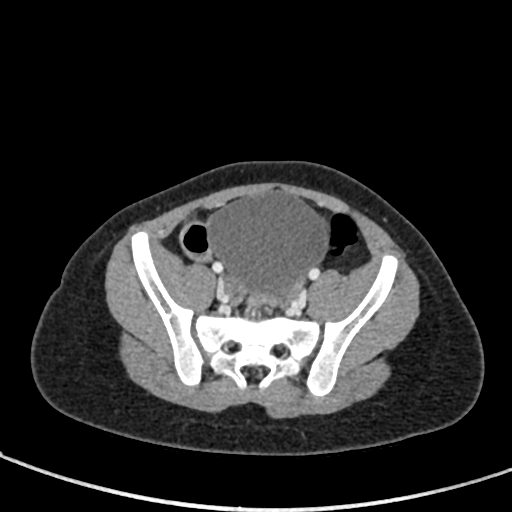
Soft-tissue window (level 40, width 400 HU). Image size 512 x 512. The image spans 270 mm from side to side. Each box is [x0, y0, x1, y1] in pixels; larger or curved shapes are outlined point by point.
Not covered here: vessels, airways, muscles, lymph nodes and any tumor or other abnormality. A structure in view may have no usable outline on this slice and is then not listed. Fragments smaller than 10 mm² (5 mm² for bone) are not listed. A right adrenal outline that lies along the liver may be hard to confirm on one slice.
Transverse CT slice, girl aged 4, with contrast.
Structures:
| Label | Position |
|---|---|
| Small bowel | [180, 222, 212, 262] |
| Large bowel | [182, 211, 197, 223]; [246, 293, 278, 307]; [328, 212, 358, 257] |
| Bladder | outline 265,191 282,191 297,197 319,218 327,236 323,256 292,288 277,295 258,293 243,283 215,251 209,232 210,218 216,212 |
| Bone | outline 138,232 144,232 147,235 155,270 168,295 180,307 193,312 190,335 202,359 199,380 195,384 188,385 180,378 166,327 135,267 132,236; outline 200,316 240,318 255,323 286,318 314,322 319,332 310,352 295,360 298,364 296,372 285,373 261,387 260,383 271,369 263,363 247,363 239,368 245,380 245,386 240,387 230,375 218,372 211,364 216,353 207,351 200,341 196,329 with a hole 228,339 242,344 242,349 232,356 219,349 with a hole 280,342 285,343 292,352 283,361 269,354 271,346; outline 387,255 397,260 397,266 385,299 351,339 341,357 331,389 321,396 315,395 308,386 308,377 322,346 326,323 339,322 353,312 373,285 382,260 |
| Body surface (skin) | outline 253,160 300,160 339,170 380,195 424,236 473,318 483,349 481,389 472,407 456,424 436,434 343,455 290,459 223,457 161,449 106,435 65,418 43,397 31,370 32,337 47,300 79,246 107,219 138,200 207,170 |